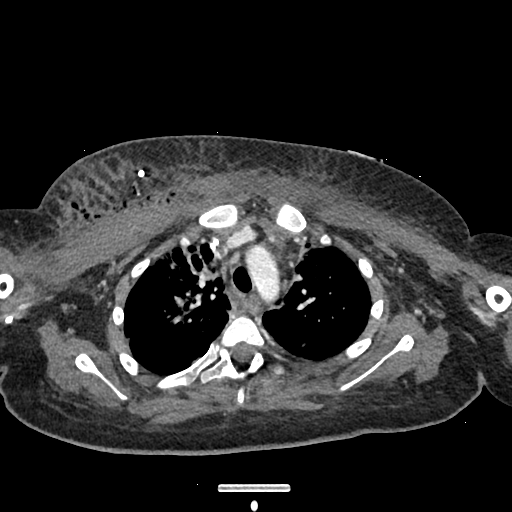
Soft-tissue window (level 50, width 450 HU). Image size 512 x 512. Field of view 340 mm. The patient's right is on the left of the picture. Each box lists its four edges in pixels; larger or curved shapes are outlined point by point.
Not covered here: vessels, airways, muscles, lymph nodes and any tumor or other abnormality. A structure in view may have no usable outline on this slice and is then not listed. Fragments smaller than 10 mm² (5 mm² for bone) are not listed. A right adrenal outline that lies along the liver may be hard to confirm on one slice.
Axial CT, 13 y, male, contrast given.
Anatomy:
| Label | Position |
|---|---|
| Spinal canal | left=233, top=344, right=252, bottom=362 |
| Right lung | outline (175, 249) (181, 251) (200, 289) (209, 282) (221, 282) (229, 308) (225, 324) (207, 350) (185, 368) (164, 374) (146, 368) (135, 358) (130, 339) (124, 332) (124, 308) (128, 295) (148, 268) (163, 260) (172, 270) (176, 268) (172, 257) with a hole (188, 290) (193, 293) (201, 291) (202, 304) (181, 322) (173, 324) (170, 320) (179, 312) (173, 297) (182, 296); left=193, top=257, right=201, bottom=267; left=201, top=246, right=212, bottom=262 |
| Left lung | outline (325, 247) (337, 248) (354, 263) (367, 285) (371, 304) (363, 330) (348, 346) (330, 357) (313, 360) (297, 356) (281, 346) (265, 328) (262, 317) (278, 308) (278, 302) (301, 279) (296, 267) (305, 255) (311, 249) with a hole (309, 298) (313, 300) (299, 310) (297, 306) |
| Esophagus | left=227, top=288, right=248, bottom=313 |
| Bones | left=1, top=273, right=13, bottom=298; outline (81, 353) (84, 353) (93, 362) (104, 378) (120, 393) (124, 395) (126, 397) (125, 399) (122, 399) (98, 375) (90, 371) (83, 371) (75, 364) (75, 359); left=112, top=306, right=123, bottom=324; left=120, top=353, right=137, bottom=375; left=131, top=259, right=149, bottom=277; outline (212, 344) (215, 347) (217, 345) (220, 349) (227, 351) (231, 364) (235, 370) (239, 374) (244, 374) (242, 377) (233, 378) (229, 376) (222, 376) (205, 381) (202, 380) (200, 377) (201, 373) (213, 367) (221, 360) (222, 358) (218, 350) (215, 353) (215, 358) (198, 372) (197, 376) (191, 383) (187, 383) (185, 385) (180, 384) (167, 388) (162, 388) (158, 385) (166, 377) (185, 370) (191, 366) (208, 351); left=199, top=205, right=236, bottom=228; left=222, top=317, right=263, bottom=346; left=238, top=390, right=243, bottom=402; left=248, top=353, right=263, bottom=371; left=276, top=204, right=306, bottom=232; left=321, top=235, right=329, bottom=243; outline (405, 335) (409, 335) (413, 340) (413, 345) (409, 350) (398, 350) (388, 356) (375, 369) (360, 380) (345, 389) (341, 389) (342, 386) (359, 377) (374, 366) (383, 357) (387, 355); outline (366, 338) (370, 339) (369, 345) (359, 355) (355, 357) (350, 357) (347, 354) (348, 348) (356, 342); left=358, top=259, right=372, bottom=277; left=371, top=300, right=383, bottom=318; left=486, top=285, right=510, bottom=312 |
| Skin surface | outline (201, 134) (307, 144) (365, 154) (433, 189) (473, 231) (510, 236) (510, 405) (483, 393) (452, 417) (425, 427) (391, 433) (365, 433) (294, 447) (213, 455) (140, 455) (100, 451) (56, 439) (16, 418) (1, 402) (0, 395) (1, 208) (34, 206) (68, 167) (108, 146) (142, 138) |